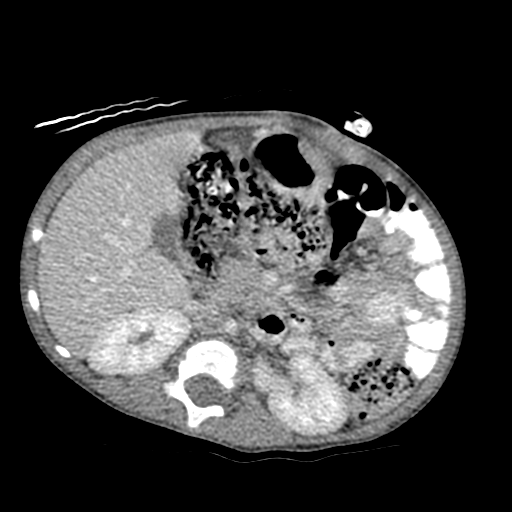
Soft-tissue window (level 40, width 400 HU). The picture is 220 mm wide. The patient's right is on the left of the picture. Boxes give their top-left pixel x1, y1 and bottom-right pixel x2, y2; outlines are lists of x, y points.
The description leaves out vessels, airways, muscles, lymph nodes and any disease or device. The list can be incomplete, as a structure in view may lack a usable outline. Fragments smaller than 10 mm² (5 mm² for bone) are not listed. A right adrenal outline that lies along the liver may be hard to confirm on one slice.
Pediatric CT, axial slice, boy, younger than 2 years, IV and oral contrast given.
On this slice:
| Organ or tissue | Where |
|---|---|
| Spinal canal | x1=186 y1=376 x2=220 y2=406 |
| Liver | outline [185, 132, 198, 132, 200, 138, 176, 175, 179, 209, 176, 213, 162, 208, 151, 216, 149, 242, 153, 251, 183, 278, 187, 300, 179, 307, 160, 303, 137, 305, 115, 315, 95, 330, 87, 355, 79, 358, 50, 331, 40, 298, 38, 261, 50, 219, 74, 181, 98, 161, 136, 144]; about 39.6 cm² on this slice |
| Gallbladder | x1=151 y1=210 x2=180 y2=264; about 2.2 cm² on this slice |
| Stomach | outline [266, 125, 283, 126, 300, 132, 330, 162, 334, 175, 324, 188, 323, 204, 314, 202, 310, 205, 298, 195, 280, 191, 251, 158, 249, 145, 252, 135]; about 8.2 cm² on this slice |
| Pancreas | x1=217 y1=256 x2=263 y2=284; about 1.8 cm² on this slice |
| Duodenum | x1=213 y1=281 x2=262 y2=299; x1=217 y1=246 x2=238 y2=258; about 1.8 cm² on this slice |
| Small intestine | outline [345, 162, 367, 166, 384, 179, 393, 181, 419, 205, 442, 248, 451, 288, 449, 323, 441, 352, 420, 383, 415, 373, 401, 361, 375, 355, 348, 370, 340, 385, 331, 371, 311, 353, 297, 350, 286, 358, 273, 346, 254, 338, 235, 309, 238, 303, 259, 299, 265, 289, 277, 285, 282, 278, 301, 276, 328, 259, 332, 230, 324, 193, 334, 180, 337, 166]; about 50.0 cm² on this slice |
| Large intestine | outline [232, 126, 255, 127, 248, 141, 248, 155, 279, 192, 297, 196, 308, 206, 316, 204, 327, 209, 330, 246, 320, 264, 295, 275, 283, 275, 279, 271, 260, 269, 256, 262, 242, 259, 236, 245, 223, 243, 215, 253, 218, 260, 216, 279, 209, 281, 196, 275, 183, 261, 177, 245, 177, 216, 182, 204, 177, 175, 198, 148, 206, 130]; outline [375, 358, 389, 358, 405, 366, 414, 375, 417, 385, 410, 396, 389, 414, 351, 428, 348, 403, 343, 390, 344, 382, 358, 365]; about 34.8 cm² on this slice |
| Right kidney | outline [148, 306, 177, 310, 190, 322, 187, 337, 169, 358, 157, 369, 141, 375, 106, 375, 92, 369, 89, 355, 97, 332, 114, 318]; about 9.7 cm² on this slice |
| Left kidney | outline [297, 353, 314, 357, 337, 384, 347, 408, 347, 418, 340, 429, 317, 435, 294, 431, 273, 415, 264, 394, 256, 388, 252, 365, 258, 354, 288, 382, 296, 396, 302, 397, 307, 385, 288, 364, 289, 359]; about 9.4 cm² on this slice |
| Skeleton | x1=29 y1=291 x2=38 y2=308; x1=57 y1=346 x2=69 y2=356; outline [210, 340, 222, 342, 233, 351, 236, 357, 236, 371, 231, 377, 233, 385, 229, 388, 216, 377, 204, 371, 198, 372, 183, 381, 183, 389, 194, 405, 200, 408, 215, 405, 220, 406, 223, 410, 222, 415, 209, 415, 194, 427, 188, 424, 189, 416, 185, 404, 170, 395, 166, 385, 174, 383, 178, 379, 179, 365, 186, 358, 186, 352, 192, 346] |
| Outer skin contour | outline [264, 110, 295, 112, 321, 120, 397, 165, 434, 206, 459, 257, 465, 311, 461, 338, 451, 366, 433, 396, 417, 412, 372, 439, 310, 451, 283, 447, 241, 451, 146, 421, 104, 402, 58, 368, 38, 344, 24, 312, 21, 257, 30, 217, 48, 183, 80, 147, 115, 128, 145, 120, 182, 114] |